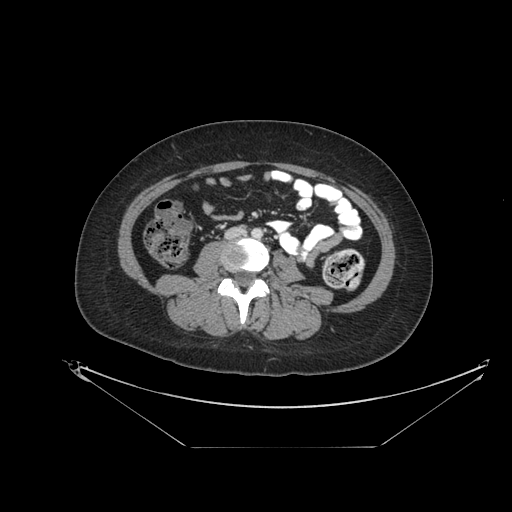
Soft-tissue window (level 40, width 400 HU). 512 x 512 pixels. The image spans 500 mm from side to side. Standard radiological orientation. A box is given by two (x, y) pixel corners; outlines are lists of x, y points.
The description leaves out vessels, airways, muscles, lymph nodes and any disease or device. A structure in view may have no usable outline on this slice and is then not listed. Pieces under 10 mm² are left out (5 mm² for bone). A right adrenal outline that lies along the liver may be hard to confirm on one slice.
Axial CT image, female aged 16, with intravenous and oral contrast.
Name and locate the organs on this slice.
Small intestine: outline (204, 200) (215, 207) (215, 209) (211, 212) (214, 215) (236, 215) (240, 210) (243, 212) (244, 215) (240, 220) (215, 219) (205, 213) (202, 206); (205, 177)-(216, 185); (219, 176)-(231, 186); (237, 174)-(252, 180); (264, 170)-(293, 182); outline (297, 178) (305, 180) (313, 186) (324, 183) (339, 189) (343, 196) (350, 201) (351, 207) (358, 211) (361, 219) (359, 225) (363, 229) (363, 233) (358, 239) (349, 239) (345, 236) (333, 247) (319, 254) (312, 267) (288, 253) (281, 246) (276, 230) (266, 223) (272, 220) (291, 221) (292, 224) (287, 231) (302, 244) (308, 233) (318, 224) (329, 226) (337, 233) (340, 231) (338, 214) (334, 210) (334, 205) (327, 199) (313, 193) (310, 207) (305, 210) (296, 209) (296, 203) (301, 197) (293, 188)
Large intestine: outline (162, 199) (180, 200) (183, 203) (183, 217) (192, 223) (188, 240) (188, 258) (181, 266) (175, 269) (166, 268) (159, 263) (149, 253) (143, 241) (144, 230) (155, 216) (154, 208) (156, 204); (194, 184)-(198, 189); (322, 248)-(364, 291)
Bones: outline (225, 278) (230, 279) (233, 285) (242, 294) (245, 294) (257, 279) (262, 280) (267, 286) (268, 291) (264, 295) (253, 297) (250, 300) (248, 304) (247, 314) (243, 323) (240, 321) (240, 311) (237, 302) (232, 297) (222, 295) (218, 292) (218, 287); (238, 238)-(268, 271)
Skin surface: outline (226, 120) (286, 120) (327, 128) (372, 151) (399, 179) (429, 238) (433, 281) (419, 323) (393, 353) (364, 367) (323, 375) (271, 377) (216, 373) (184, 367) (119, 343) (101, 335) (86, 322) (76, 303) (74, 272) (82, 229) (100, 193) (136, 155) (152, 144) (188, 128)